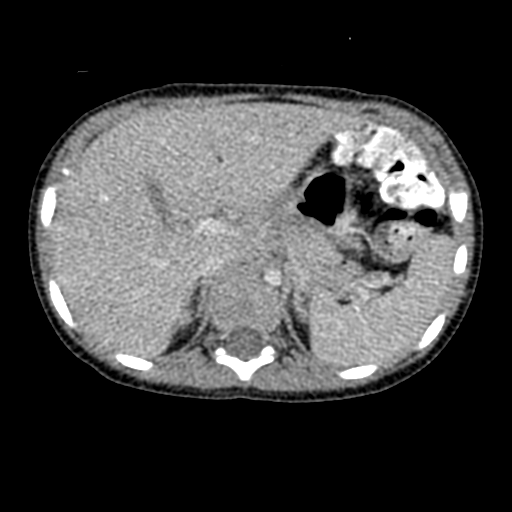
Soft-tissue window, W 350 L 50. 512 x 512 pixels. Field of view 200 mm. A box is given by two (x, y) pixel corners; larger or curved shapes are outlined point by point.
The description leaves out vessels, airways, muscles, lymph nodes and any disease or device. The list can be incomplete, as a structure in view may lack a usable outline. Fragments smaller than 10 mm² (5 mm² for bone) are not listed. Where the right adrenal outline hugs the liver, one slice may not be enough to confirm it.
Transverse CT slice, female, younger than 2 years, IV and oral contrast given.
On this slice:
Liver at outline (258, 102) (314, 106) (359, 119) (334, 131) (312, 152) (279, 198) (269, 226) (256, 246) (235, 257) (208, 256) (200, 262) (191, 294) (179, 311) (171, 339) (162, 352) (151, 357) (137, 356) (109, 349) (93, 340) (79, 325) (60, 289) (52, 251) (60, 199) (84, 150) (107, 129) (144, 112) with a hole (147, 173) (158, 179) (166, 193) (172, 211) (167, 222) (153, 213) (145, 199) (142, 179). Gallbladder at outline (147, 174) (150, 174) (157, 179) (165, 193) (171, 211) (171, 217) (167, 221) (161, 220) (154, 213) (146, 199) (143, 190) (143, 179). Right kidney: (178, 309)-(194, 326). Right adrenal at (197, 280)-(209, 317). Vertebral canal at (226, 328)-(260, 358). The pancreas is at outline (281, 216) (289, 216) (306, 224) (336, 248) (338, 254) (333, 261) (333, 273) (341, 282) (355, 285) (357, 290) (354, 293) (335, 297) (320, 291) (311, 292) (306, 288) (280, 233) (278, 221). The stomach is at outline (325, 167) (342, 171) (349, 180) (350, 223) (353, 234) (359, 242) (358, 246) (353, 249) (341, 248) (314, 226) (287, 213) (283, 208) (285, 202) (314, 171); (335, 257)-(364, 281). Left adrenal at (293, 287)-(307, 323). The spleen is at outline (439, 233) (448, 235) (454, 245) (451, 271) (435, 311) (412, 341) (382, 359) (360, 364) (329, 362) (311, 350) (309, 310) (314, 296) (322, 294) (346, 306) (364, 306) (399, 287) (406, 278) (414, 253) (427, 239). Large bowel at outline (364, 121) (397, 130) (410, 138) (425, 156) (445, 192) (437, 224) (402, 262) (384, 260) (373, 246) (374, 227) (387, 203) (379, 194) (380, 184) (372, 171) (357, 164) (338, 166) (330, 160) (335, 134). Small bowel at (353, 186)-(379, 226). The bone is at (41, 187)-(55, 225); (49, 281)-(73, 325); (116, 354)-(151, 370); outline (268, 346) (273, 350) (271, 354) (273, 359) (270, 362) (259, 366) (250, 375) (248, 379) (241, 379) (231, 367) (219, 363) (216, 360) (216, 351) (220, 348) (224, 351) (226, 355) (235, 357) (243, 362) (247, 362) (251, 359) (259, 357) (261, 355) (262, 350); (340, 365)-(375, 378); (419, 314)-(444, 347); (450, 192)-(467, 221); (453, 246)-(466, 273). The body surface (skin) is at outline (172, 82) (341, 86) (408, 102) (443, 127) (463, 156) (476, 184) (482, 209) (483, 247) (469, 307) (451, 339) (432, 361) (404, 381) (376, 393) (334, 401) (288, 403) (195, 399) (143, 391) (104, 377) (67, 348) (43, 310) (29, 261) (28, 211) (38, 170) (59, 136) (90, 108) (126, 92).